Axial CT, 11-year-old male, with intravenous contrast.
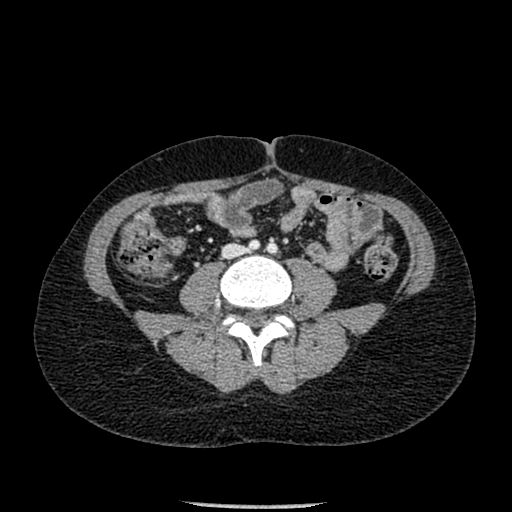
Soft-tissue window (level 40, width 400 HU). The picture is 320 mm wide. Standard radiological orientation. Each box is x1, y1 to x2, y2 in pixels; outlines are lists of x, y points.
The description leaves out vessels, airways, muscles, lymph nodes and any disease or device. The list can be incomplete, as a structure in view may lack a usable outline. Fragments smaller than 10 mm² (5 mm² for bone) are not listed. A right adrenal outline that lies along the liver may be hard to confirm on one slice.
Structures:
Small intestine: outline [265, 179, 276, 179, 284, 186, 285, 190, 280, 197, 249, 210, 256, 231, 256, 234, 251, 237, 232, 235, 211, 221, 207, 216, 205, 207, 199, 203, 176, 203, 152, 209, 148, 208, 150, 204, 159, 200, 182, 194, 214, 193, 226, 195, 243, 185]; outline [295, 186, 351, 196, 371, 202, 381, 209, 381, 230, 371, 235, 353, 253, 344, 270, 331, 271, 310, 260, 303, 251, 312, 242, 328, 247, 327, 219, 317, 207, 309, 205, 304, 217, 293, 229, 281, 229, 281, 217, 293, 206, 290, 190]. The large intestine is at outline [139, 218, 154, 218, 167, 231, 183, 237, 187, 242, 184, 255, 175, 268, 164, 277, 150, 278, 132, 275, 126, 272, 120, 264, 118, 255, 120, 234, 129, 222]; x1=363 y1=238 x2=398 y2=281. The bones are at outline [254, 256, 272, 260, 286, 273, 291, 284, 291, 290, 280, 303, 263, 307, 237, 305, 230, 302, 222, 293, 220, 283, 229, 268, 245, 258]; outline [278, 316, 286, 317, 289, 319, 292, 325, 288, 327, 283, 323, 281, 324, 286, 333, 284, 335, 272, 338, 263, 347, 261, 351, 261, 363, 259, 365, 254, 364, 251, 350, 247, 342, 240, 336, 233, 335, 230, 333, 229, 330, 234, 323, 224, 323, 224, 321, 230, 317, 235, 322, 241, 322, 246, 325, 252, 334, 257, 337, 266, 326, 272, 322, 275, 322]. Skin surface: outline [293, 134, 336, 140, 385, 160, 410, 178, 449, 223, 467, 261, 475, 299, 473, 352, 467, 371, 455, 391, 438, 409, 414, 426, 390, 437, 345, 446, 243, 443, 190, 448, 155, 445, 110, 433, 70, 410, 54, 393, 40, 369, 33, 327, 46, 269, 88, 204, 123, 171, 175, 144, 213, 135, 268, 140].